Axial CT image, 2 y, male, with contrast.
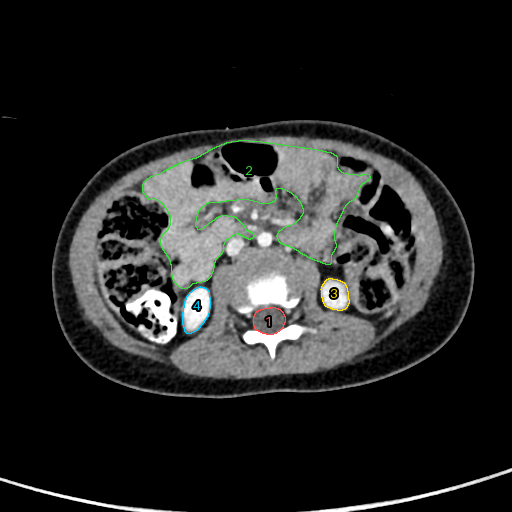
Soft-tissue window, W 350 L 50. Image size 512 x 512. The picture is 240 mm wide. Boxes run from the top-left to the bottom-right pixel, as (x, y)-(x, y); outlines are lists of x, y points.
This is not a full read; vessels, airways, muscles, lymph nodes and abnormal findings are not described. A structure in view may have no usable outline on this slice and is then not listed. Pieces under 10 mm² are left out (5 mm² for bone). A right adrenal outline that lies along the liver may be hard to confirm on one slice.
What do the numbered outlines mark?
1: spinal canal
2: small intestine
3: left kidney
4: right kidney
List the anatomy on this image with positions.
- Large intestine: outline (127, 190) (137, 191) (149, 201) (157, 201) (168, 217) (158, 244) (169, 267) (170, 278) (179, 292) (179, 311) (177, 332) (165, 344) (153, 342) (123, 323) (106, 302) (100, 287) (95, 258) (97, 225) (110, 200); outline (344, 154) (369, 160) (380, 169) (410, 207) (417, 229) (417, 243) (409, 256) (409, 285) (394, 303) (375, 313) (359, 311) (351, 305) (344, 272) (332, 259) (338, 250) (336, 229) (344, 211) (371, 179) (369, 172) (354, 173) (341, 169) (339, 157)
- Small intestine: outline (238, 140) (331, 152) (337, 156) (337, 166) (342, 172) (369, 174) (370, 178) (345, 206) (336, 224) (336, 247) (330, 264) (307, 257) (278, 241) (278, 231) (294, 223) (303, 212) (297, 198) (284, 189) (277, 188) (276, 198) (270, 203) (248, 199) (207, 203) (198, 211) (195, 222) (198, 229) (218, 216) (227, 215) (236, 217) (254, 236) (248, 239) (236, 233) (227, 239) (222, 253) (215, 260) (211, 276) (181, 288) (172, 279) (170, 261) (160, 245) (160, 238) (170, 224) (170, 216) (158, 200) (146, 197) (142, 184) (150, 176) (180, 162)
- Right kidney: (182, 286)-(210, 333)
- Spinal canal: (253, 307)-(285, 334)
- Left kidney: (320, 278)-(349, 310)
- Skeleton: outline (290, 325) (296, 325) (303, 329) (295, 339) (287, 338) (280, 340) (276, 344) (273, 357) (270, 355) (267, 346) (263, 342) (256, 342) (250, 344) (246, 342) (243, 337) (246, 332) (252, 330) (258, 331) (263, 334) (274, 334); (248, 276)-(297, 307)
- Outer skin contour: outline (298, 118) (351, 124) (398, 144) (430, 168) (455, 200) (471, 240) (473, 287) (465, 314) (447, 342) (416, 365) (384, 379) (313, 393) (273, 392) (221, 399) (176, 397) (127, 387) (89, 367) (64, 336) (52, 295) (52, 259) (58, 234) (72, 203) (86, 183) (119, 154) (154, 138) (190, 130) (246, 128)